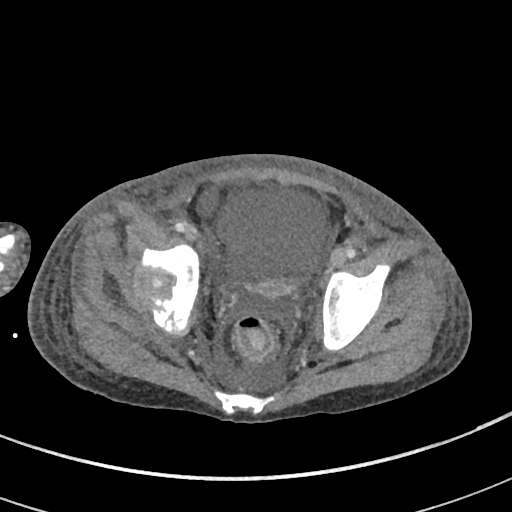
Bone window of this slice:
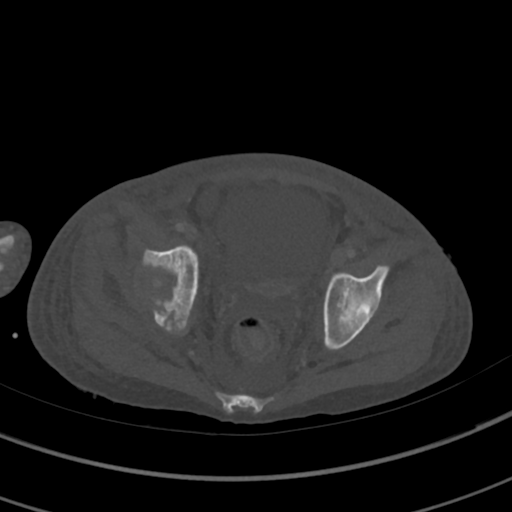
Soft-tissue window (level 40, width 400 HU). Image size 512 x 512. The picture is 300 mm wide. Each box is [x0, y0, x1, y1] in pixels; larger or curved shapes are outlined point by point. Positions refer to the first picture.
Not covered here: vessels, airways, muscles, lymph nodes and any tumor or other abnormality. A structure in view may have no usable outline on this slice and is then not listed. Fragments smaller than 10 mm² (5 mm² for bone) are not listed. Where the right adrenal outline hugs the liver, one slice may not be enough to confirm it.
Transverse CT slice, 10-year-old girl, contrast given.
Outlined structures:
- Right femoral head: [151, 275, 163, 288]
- Rectum: [232, 315, 275, 366]
- Uterus and cervix: [244, 281, 297, 297]
- Other bones: [0, 236, 13, 252]; outline 181,245 188,246 197,256 197,292 185,326 171,332 156,322 154,313 163,309 158,301 163,302 171,298 172,289 177,278 173,273 162,267 144,264 143,256 148,249 162,251; [217, 393, 264, 411]; outline 378,266 386,266 388,271 374,313 361,331 348,343 338,349 328,348 324,343 323,312 324,297 330,279 339,272 346,272 359,278 363,277
- Skin surface: outline 244,153 283,154 327,164 378,189 421,223 452,263 469,300 469,344 451,372 410,395 358,411 241,424 189,411 114,401 76,386 47,362 28,330 29,279 26,277 1,295 0,292 1,221 14,223 26,232 33,257 37,260 69,219 106,190 184,162